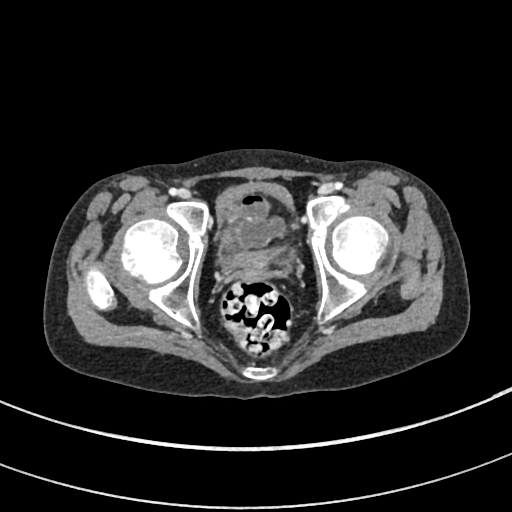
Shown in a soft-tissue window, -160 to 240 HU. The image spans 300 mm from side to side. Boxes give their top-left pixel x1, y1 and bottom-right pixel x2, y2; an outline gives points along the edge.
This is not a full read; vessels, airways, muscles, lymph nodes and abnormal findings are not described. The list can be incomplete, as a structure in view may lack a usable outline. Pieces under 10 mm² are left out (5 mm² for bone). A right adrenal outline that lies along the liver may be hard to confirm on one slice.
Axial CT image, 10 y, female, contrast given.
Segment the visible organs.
The right proximal femur is at x1=87 y1=270 x2=113 y2=307; outline [149, 219, 163, 221, 177, 232, 175, 250, 181, 259, 179, 267, 172, 275, 156, 283, 146, 282, 131, 274, 122, 262, 126, 232, 134, 224]; 12.9 cm². The small intestine is at outline [252, 193, 259, 194, 271, 202, 268, 217, 280, 215, 285, 220, 285, 237, 273, 240, 267, 245, 271, 247, 290, 243, 297, 249, 291, 269, 283, 277, 275, 278, 258, 267, 242, 267, 223, 273, 216, 265, 216, 254, 228, 212, 237, 200]; 16.0 cm². Rectum: outline [244, 280, 272, 283, 283, 293, 292, 308, 287, 342, 265, 357, 252, 357, 240, 349, 222, 319, 220, 303, 223, 294, 236, 282]; 15.0 cm². The uterus and cervix are at x1=238 y1=269 x2=271 y2=277. The left proximal femur is at outline [355, 216, 366, 216, 375, 220, 386, 230, 388, 235, 387, 244, 375, 262, 373, 269, 361, 274, 341, 267, 333, 255, 332, 234, 334, 228, 346, 219]; 8.7 cm². Other bones at outline [177, 202, 200, 202, 207, 208, 205, 230, 200, 237, 203, 248, 193, 281, 193, 305, 197, 321, 190, 325, 173, 318, 150, 298, 152, 290, 175, 281, 188, 266, 190, 257, 189, 234, 167, 212, 168, 207]; x1=246 y1=368 x2=271 y2=379; outline [328, 196, 341, 198, 347, 205, 347, 209, 339, 213, 326, 227, 323, 245, 327, 260, 337, 272, 359, 282, 364, 287, 365, 292, 341, 311, 323, 321, 320, 318, 322, 280, 312, 246, 314, 230, 308, 217, 308, 203, 316, 198]. Skin surface: outline [240, 148, 286, 150, 330, 161, 374, 160, 396, 166, 422, 180, 445, 205, 465, 262, 469, 320, 459, 342, 441, 357, 387, 379, 341, 391, 310, 392, 275, 399, 222, 399, 155, 393, 95, 379, 61, 363, 46, 341, 42, 306, 56, 238, 78, 199, 91, 186, 118, 172, 150, 164, 185, 162].